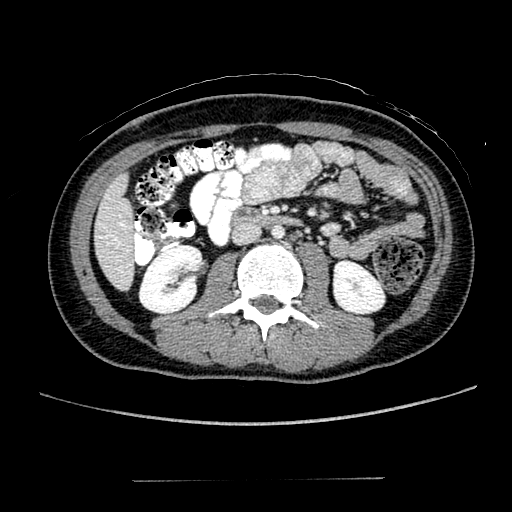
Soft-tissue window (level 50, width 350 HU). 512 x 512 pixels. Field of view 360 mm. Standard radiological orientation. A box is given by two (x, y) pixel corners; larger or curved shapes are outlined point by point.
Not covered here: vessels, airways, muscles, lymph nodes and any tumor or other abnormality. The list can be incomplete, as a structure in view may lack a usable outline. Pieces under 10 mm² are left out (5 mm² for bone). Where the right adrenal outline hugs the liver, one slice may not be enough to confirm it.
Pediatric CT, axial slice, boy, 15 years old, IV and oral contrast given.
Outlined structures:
- Vertebral canal: outline (263, 294) (273, 296) (279, 301) (278, 307) (269, 314) (262, 313) (254, 303) (255, 298)
- Liver: outline (124, 172) (128, 173) (124, 196) (129, 201) (133, 213) (134, 251) (131, 282) (126, 290) (121, 290) (112, 284) (100, 265) (95, 249) (94, 225) (102, 197) (111, 183)
- Duodenum: outline (246, 216) (288, 216) (302, 222) (303, 224) (294, 225) (274, 223) (269, 228) (258, 223) (248, 221) (243, 221) (235, 224) (232, 223) (234, 219)
- Small bowel: outline (317, 140) (336, 140) (346, 146) (361, 148) (379, 161) (405, 170) (417, 193) (417, 202) (410, 205) (387, 195) (356, 166) (341, 167) (330, 163) (307, 183) (299, 196) (238, 207) (229, 220) (229, 241) (223, 246) (215, 245) (207, 228) (199, 224) (190, 204) (189, 196) (195, 183) (210, 172) (239, 167) (261, 145) (284, 144) (290, 147); outline (345, 170) (355, 170) (364, 193) (364, 202) (362, 204) (351, 205) (333, 198) (316, 197) (313, 194) (313, 192) (321, 185) (334, 182) (339, 175); outline (415, 212) (421, 213) (425, 218) (423, 227) (426, 232) (424, 236) (417, 238) (401, 233) (383, 235) (375, 241) (369, 255) (364, 259) (337, 259) (333, 257) (329, 249) (328, 239) (321, 230) (326, 224) (337, 223) (340, 226) (339, 232) (344, 238) (356, 240) (382, 226) (405, 220) (411, 213)
- Large bowel: outline (203, 137) (253, 147) (254, 152) (234, 167) (199, 172) (180, 183) (167, 208) (182, 205) (191, 210) (196, 226) (194, 236) (164, 242) (145, 264) (139, 264) (136, 261) (137, 198) (134, 190) (137, 178) (153, 167) (160, 155) (175, 152); outline (389, 236) (403, 236) (414, 240) (425, 251) (425, 260) (419, 276) (407, 289) (398, 294) (390, 293) (384, 287) (373, 261) (374, 247) (381, 239)
- Right kidney: outline (178, 245) (194, 246) (201, 253) (201, 264) (195, 272) (197, 284) (195, 297) (186, 307) (178, 311) (167, 313) (151, 311) (145, 308) (139, 300) (139, 288) (144, 273) (156, 256)
- Left kidney: outline (340, 261) (354, 262) (375, 278) (385, 295) (384, 303) (379, 309) (366, 314) (357, 314) (343, 309) (337, 303) (333, 292) (333, 274) (334, 266)
- Bone: outline (272, 245) (283, 247) (299, 265) (303, 279) (301, 289) (291, 299) (290, 306) (314, 322) (317, 325) (315, 327) (306, 320) (290, 315) (285, 322) (272, 324) (263, 337) (260, 326) (253, 320) (247, 319) (242, 309) (222, 311) (225, 306) (242, 296) (238, 286) (238, 268) (243, 258) (259, 246) with a hole (263, 293) (272, 294) (282, 302) (277, 310) (266, 313) (247, 302) (249, 297)
- Body surface (skin): outline (249, 93) (348, 102) (390, 114) (411, 128) (448, 167) (467, 206) (475, 256) (465, 303) (452, 326) (433, 346) (410, 359) (351, 379) (300, 387) (266, 380) (179, 379) (123, 369) (94, 356) (69, 330) (52, 295) (48, 275) (48, 238) (62, 191) (78, 165) (105, 137) (143, 113) (205, 96)